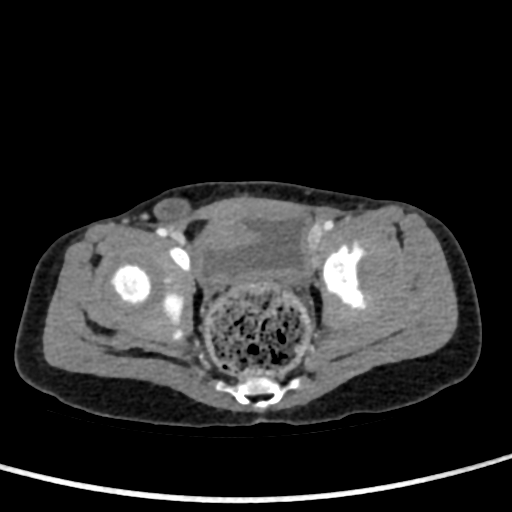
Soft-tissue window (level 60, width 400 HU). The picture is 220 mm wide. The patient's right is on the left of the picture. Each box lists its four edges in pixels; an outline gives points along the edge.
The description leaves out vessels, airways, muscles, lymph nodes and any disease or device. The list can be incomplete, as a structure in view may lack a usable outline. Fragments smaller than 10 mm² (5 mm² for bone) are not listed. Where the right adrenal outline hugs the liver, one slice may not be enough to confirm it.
Pediatric CT, axial slice, boy, 3 years old, contrast given.
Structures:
The small intestine is at left=210, top=225, right=233, bottom=239. Urinary bladder at outline (297, 212) (307, 212) (311, 217) (305, 236) (310, 259) (306, 275) (209, 281) (198, 278) (196, 259) (204, 239) (235, 238) (233, 230) (226, 224) (218, 223) (219, 220) (237, 214) (275, 216); about 11.9 cm² on this slice. The rectum is at outline (258, 281) (275, 282) (293, 291) (310, 319) (310, 338) (305, 353) (297, 366) (283, 376) (260, 373) (230, 375) (215, 364) (204, 342) (204, 318) (211, 304) (236, 285); about 15.6 cm² on this slice. The gonad (testis) is at left=154, top=198, right=189, bottom=220; about 1.2 cm² on this slice. Right femoral head: left=111, top=264, right=150, bottom=303; about 2.2 cm² on this slice. Other bones at left=165, top=295, right=181, bottom=320; left=170, top=248, right=189, bottom=269; outline (254, 378) (265, 378) (274, 384) (277, 382) (282, 386) (285, 386) (290, 380) (296, 379) (299, 382) (299, 386) (296, 390) (283, 394) (280, 399) (275, 403) (269, 403) (263, 407) (258, 406) (256, 404) (262, 401) (267, 402) (270, 400) (274, 396) (272, 392) (268, 391) (264, 393) (246, 393) (244, 397) (248, 402) (244, 404) (239, 402) (233, 394) (228, 391) (219, 390) (216, 387) (220, 382) (225, 387) (231, 387) (236, 384) (242, 385); left=324, top=245, right=364, bottom=307. Outer skin contour at outline (236, 180) (294, 183) (393, 200) (417, 207) (439, 220) (459, 244) (477, 294) (481, 346) (470, 372) (447, 389) (392, 411) (314, 425) (240, 428) (178, 428) (109, 419) (72, 408) (36, 389) (22, 377) (15, 360) (18, 325) (34, 270) (56, 240) (76, 228) (120, 213) (172, 188).